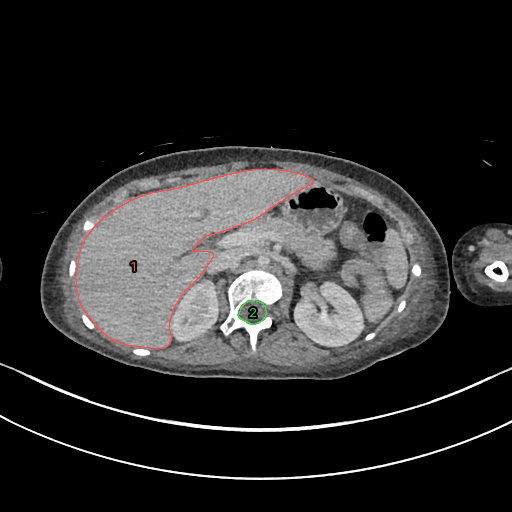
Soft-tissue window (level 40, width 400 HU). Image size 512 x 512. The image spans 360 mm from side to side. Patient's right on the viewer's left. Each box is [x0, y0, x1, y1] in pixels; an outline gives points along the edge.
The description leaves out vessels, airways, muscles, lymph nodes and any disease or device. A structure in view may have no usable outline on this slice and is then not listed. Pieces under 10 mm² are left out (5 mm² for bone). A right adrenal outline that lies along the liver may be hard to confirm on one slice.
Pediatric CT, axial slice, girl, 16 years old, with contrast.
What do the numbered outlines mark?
1: liver
2: spinal canal
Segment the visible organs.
| Organ or tissue | Where |
|---|---|
| Liver | outline 252,169 292,171 310,177 313,182 255,219 207,235 192,249 210,251 213,257 175,305 169,322 171,340 166,347 126,345 104,334 82,308 76,289 78,256 91,229 117,207 144,194; 100.2 cm² |
| Right kidney | [172, 280, 218, 341]; 10.1 cm² |
| Spinal canal | [238, 300, 266, 324] |
| Pancreas | outline 262,219 281,220 309,234 332,241 336,247 336,255 332,263 322,270 312,269 277,235 272,233 241,232 239,230 246,224; 10.3 cm² |
| Stomach | [281, 184, 344, 234]; 11.4 cm² |
| Left kidney | outline 327,282 333,282 343,288 357,303 363,317 363,328 360,334 344,345 320,345 309,338 294,320 294,307 303,299 311,301 320,313 328,313 333,310 332,305 325,299 319,289 322,284; 14.8 cm² |
| Large intestine | [339, 220, 371, 259]; [360, 273, 393, 324]; 10.3 cm² |
| Small intestine | outline 367,211 379,214 386,223 383,254 383,266 385,272 382,273 374,271 363,275 359,279 361,287 353,289 347,287 342,281 340,269 342,264 348,259 359,258 365,261 370,261 373,258 370,243 361,227 362,217; 8.7 cm² |
| Spleen | [385, 228, 407, 288]; 5.2 cm² |
| Bones | [69, 261, 75, 275]; [82, 315, 93, 328]; [84, 221, 93, 229]; [134, 349, 149, 355]; outline 256,270 271,274 279,282 281,295 270,304 257,298 250,298 243,302 238,308 237,316 248,324 258,324 267,317 271,319 270,326 261,329 257,333 254,349 250,341 250,335 243,326 235,328 227,334 221,329 221,326 230,312 228,293 230,286 242,274; [367, 334, 372, 339]; [398, 301, 405, 311]; [412, 265, 419, 275]; [484, 261, 508, 282] |
| Skin surface | outline 211,146 263,146 327,154 370,168 398,184 430,220 446,254 450,302 438,328 415,347 358,373 337,379 310,380 167,375 96,353 60,332 44,312 40,286 50,246 69,215 93,190 125,168 161,154; outline 492,222 511,225 510,305 479,305 467,299 457,288 453,268 450,267 450,258 453,257 458,240 472,228 |